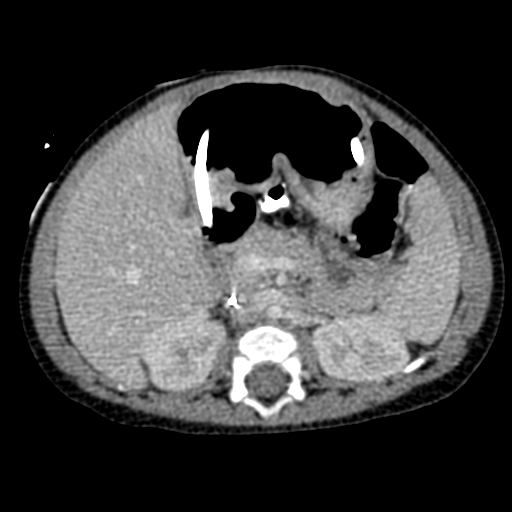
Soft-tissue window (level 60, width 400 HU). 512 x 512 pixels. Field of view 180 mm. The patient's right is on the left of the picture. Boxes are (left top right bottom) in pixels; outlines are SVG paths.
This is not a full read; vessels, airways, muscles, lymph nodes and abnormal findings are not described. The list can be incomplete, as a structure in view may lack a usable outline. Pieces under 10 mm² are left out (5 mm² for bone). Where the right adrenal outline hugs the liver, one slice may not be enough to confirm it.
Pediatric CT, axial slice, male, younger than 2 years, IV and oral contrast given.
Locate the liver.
Outline M178 99L182 101L172 119L171 134L188 194L186 215L194 218L205 249L211 254L229 256L233 269L249 281V287L243 293L223 296L214 305L193 307L156 325L143 338L137 351L147 385L135 388L94 366L70 337L55 288L57 239L68 201L99 158L142 116Z.
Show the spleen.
Outline M429 174L439 185L453 222L459 286L444 331L432 343L422 344L407 338L378 315L376 294L385 271L404 262L415 252L406 231L409 201L416 186Z.
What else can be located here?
- Right kidney: outline M200 308L207 309L209 317L220 322L225 330V337L210 371L200 384L191 389L171 390L157 386L151 381L150 372L141 358L142 345L148 336L162 325Z
- Stomach: outline M252 78L306 86L350 103L363 116L370 147L369 185L363 201L342 222L329 225L321 220L295 192L282 171H278L263 188L252 190L198 175L184 163L174 138V123L182 106L209 88Z
- Duodenum: outline M190 176L243 190L255 197L258 205L257 217L244 237L232 248L225 251H213L206 246L197 220L189 182Z
- Pancreas: outline M255 229L277 232L312 247L319 255L327 283L337 292L345 291L359 276L371 277L373 292L371 306L368 309H346L332 314L317 310L310 298V278L292 260L284 256L262 257L253 253L239 255L236 253L245 238Z
- Spinal canal: (248 364 285 395)
- Large intestine: (259 181 290 212); outline M375 119L385 122L403 134L418 149L428 165V169L404 199V217L399 224V196L402 182L394 177L379 173L375 168L370 136V123Z
- Small intestine: outline M380 178L400 183L396 221L399 237L395 249L377 281L370 274L361 273L343 290L335 289L328 280L320 252L311 244L279 229L274 221L279 213L293 210L307 224L339 226L357 213L374 182Z; (292 269 305 283)
- Left kidney: outline M349 311L371 315L401 337L408 351V360L402 368L385 377L367 381L340 379L324 371L314 349L312 333L336 316Z
- Skeleton: outline M263 326L277 328L293 337L296 346L287 356L289 358L295 356L299 361L300 373L298 378L303 391L301 399H297L288 393L293 377L279 362L268 359L254 363L243 377L247 398L268 410L284 398L289 397L291 399L267 415H263L242 398L238 401L231 398L234 359L239 356L247 357L239 349V341L249 331Z; (406 356 425 371)
- Outer skin contour: outline M276 64L320 66L347 74L380 90L414 114L469 175L491 214L505 274L501 319L487 354L467 381L440 401L398 415L309 431L196 435L134 427L107 419L68 398L53 385L37 363L26 340L19 310L18 286L24 244L30 220L44 191L80 143L99 124L154 86L201 70H240Z